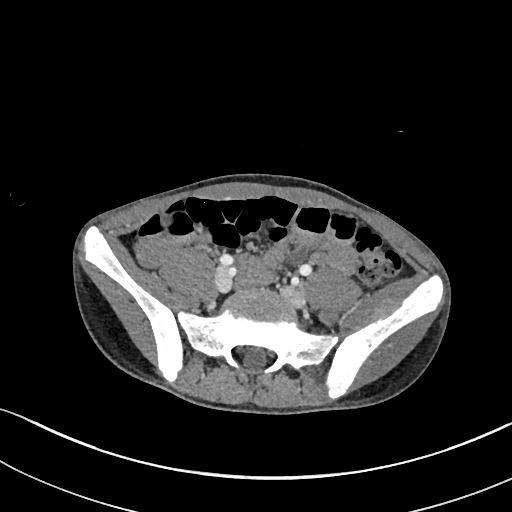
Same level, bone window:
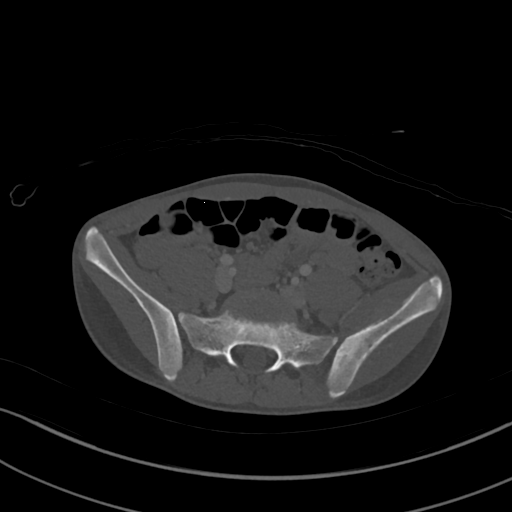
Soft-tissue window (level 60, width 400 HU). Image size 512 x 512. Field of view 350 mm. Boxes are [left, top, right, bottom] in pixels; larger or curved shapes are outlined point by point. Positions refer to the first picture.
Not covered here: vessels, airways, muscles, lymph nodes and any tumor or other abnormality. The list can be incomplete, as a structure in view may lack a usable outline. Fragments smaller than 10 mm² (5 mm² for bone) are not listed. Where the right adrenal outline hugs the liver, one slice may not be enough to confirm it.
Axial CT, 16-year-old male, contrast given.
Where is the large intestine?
At [353, 225, 402, 288].
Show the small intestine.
Outline 190,195 210,199 276,195 301,206 325,207 355,214 358,223 351,239 358,256 355,271 349,276 328,265 302,262 280,268 266,286 234,289 236,264 232,252 204,243 178,247 154,269 140,266 133,254 133,239 139,223 175,200.
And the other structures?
- Bones: outline 92,227 102,235 127,274 167,307 176,319 181,312 213,318 227,311 235,318 256,322 293,323 307,334 335,337 337,340 317,363 299,367 285,363 274,371 268,371 277,359 273,350 260,345 236,345 230,350 235,362 231,365 222,355 209,355 195,348 178,322 181,367 170,381 158,366 156,341 145,312 122,285 86,258 85,236; outline 433,276 440,279 442,286 441,297 435,308 384,338 362,362 346,390 337,397 331,397 327,383 328,374 336,351 344,339 390,316 422,283
- Skin surface: outline 230,174 277,174 324,184 387,216 418,238 436,256 449,281 447,322 433,358 407,388 379,403 350,409 290,414 227,411 192,403 142,381 117,367 98,348 80,314 74,287 72,257 82,228 94,217 124,204